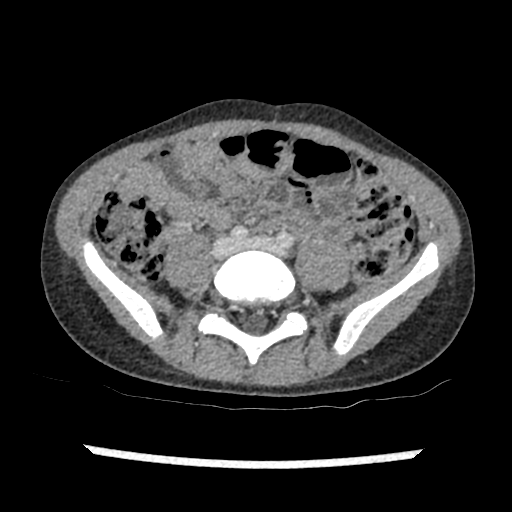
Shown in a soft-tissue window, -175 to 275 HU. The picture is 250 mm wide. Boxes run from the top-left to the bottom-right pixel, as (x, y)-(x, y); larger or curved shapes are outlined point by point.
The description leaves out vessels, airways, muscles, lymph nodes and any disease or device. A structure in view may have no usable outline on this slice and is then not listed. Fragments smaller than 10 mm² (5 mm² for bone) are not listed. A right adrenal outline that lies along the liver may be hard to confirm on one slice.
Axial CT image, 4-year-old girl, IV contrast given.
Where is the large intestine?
Outline (109, 188) (143, 195) (163, 219) (166, 231) (163, 276) (152, 287) (143, 284) (119, 265) (104, 251) (94, 236) (94, 211) (100, 197); outline (355, 153) (372, 160) (390, 177) (407, 198) (416, 219) (415, 242) (407, 261) (393, 274) (365, 284) (356, 284) (351, 273) (351, 245) (358, 237) (352, 211) (355, 172) (352, 156).
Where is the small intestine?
Outline (261, 128) (285, 130) (339, 146) (349, 153) (353, 164) (349, 196) (353, 234) (348, 239) (301, 243) (289, 231) (253, 231) (243, 224) (232, 225) (219, 233) (202, 228) (170, 238) (165, 216) (148, 196) (116, 186) (132, 166) (164, 146).
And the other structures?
- Bones: outline (87, 242) (91, 243) (105, 265) (121, 281) (139, 294) (150, 305) (162, 331) (159, 335) (154, 338) (149, 335) (138, 324) (124, 305) (88, 267) (83, 253) (83, 246); outline (291, 312) (300, 314) (304, 318) (307, 326) (306, 328) (300, 334) (284, 337) (268, 346) (260, 353) (253, 364) (250, 362) (243, 348) (231, 339) (215, 333) (204, 333) (198, 329) (200, 321) (207, 314) (211, 313) (216, 314) (218, 317) (222, 317) (246, 334) (260, 337) (278, 328) (286, 319) (286, 316); outline (249, 250) (271, 254) (290, 271) (294, 286) (285, 297) (274, 301) (262, 300) (259, 297) (253, 301) (233, 300) (219, 292) (214, 284) (216, 272) (231, 256); outline (430, 243) (435, 244) (437, 248) (438, 266) (388, 302) (364, 326) (353, 345) (344, 354) (338, 353) (334, 344) (350, 312) (360, 304) (382, 294) (402, 280) (411, 271)
- Skin surface: outline (224, 99) (274, 104) (314, 103) (341, 110) (412, 154) (450, 186) (469, 224) (474, 290) (469, 311) (459, 331) (434, 360) (405, 377) (366, 389) (298, 398) (252, 397) (181, 389) (132, 377) (98, 361) (67, 334) (48, 303) (41, 274) (44, 227) (50, 205) (61, 184) (81, 163) (106, 146) (196, 106)